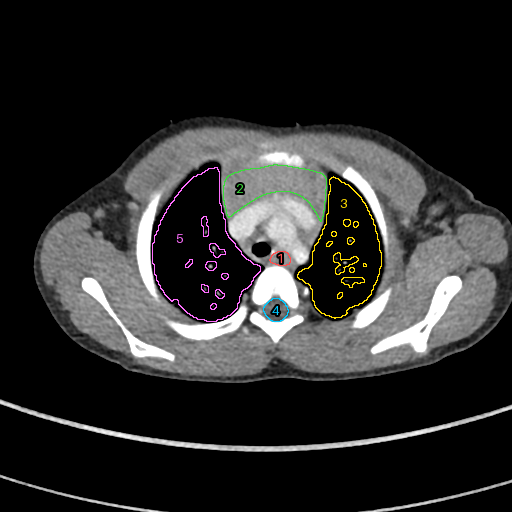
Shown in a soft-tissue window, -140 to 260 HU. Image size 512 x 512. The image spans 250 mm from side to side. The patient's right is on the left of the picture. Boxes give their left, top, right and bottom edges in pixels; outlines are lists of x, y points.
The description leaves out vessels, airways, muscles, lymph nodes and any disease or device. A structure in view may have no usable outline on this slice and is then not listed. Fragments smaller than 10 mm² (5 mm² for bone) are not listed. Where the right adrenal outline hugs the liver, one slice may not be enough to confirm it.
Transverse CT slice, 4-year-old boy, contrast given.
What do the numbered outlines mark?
1: esophagus
2: thymus
3: left lung
4: spinal canal
5: right lung
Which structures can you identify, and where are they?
Spinal canal: outline (272, 298) (279, 298) (287, 306) (287, 315) (280, 321) (270, 320) (263, 311) (264, 305). Right lung at outline (214, 167) (219, 171) (219, 202) (225, 230) (241, 253) (260, 266) (260, 271) (241, 292) (237, 308) (230, 315) (206, 321) (193, 317) (176, 299) (171, 301) (164, 294) (154, 274) (152, 243) (160, 220) (181, 188) (193, 176) with a hole (211, 243) (225, 253) (216, 257) (209, 248). Left lung at outline (333, 176) (348, 184) (365, 203) (375, 225) (381, 252) (381, 266) (371, 294) (362, 303) (350, 307) (345, 315) (335, 318) (315, 307) (310, 286) (297, 277) (299, 271) (312, 263) (314, 245) (326, 223) (329, 179) with a hole (338, 252) (341, 260) (354, 256) (358, 259) (337, 274) (335, 269) (340, 264) (333, 260) (333, 256) with a hole (344, 277) (361, 277) (364, 281) (354, 282) (350, 287) (341, 281). The thymus is at outline (273, 164) (309, 169) (325, 176) (325, 201) (321, 221) (305, 199) (289, 191) (264, 194) (231, 216) (227, 216) (223, 200) (223, 185) (226, 177) (240, 170). The esophagus is at left=269, top=251, right=290, bottom=265. Bones at outline (87, 277) (93, 278) (99, 284) (112, 311) (122, 325) (134, 337) (146, 344) (155, 346) (172, 354) (174, 357) (173, 359) (170, 360) (159, 356) (148, 355) (140, 357) (134, 355) (131, 352) (130, 345) (122, 328) (109, 314) (107, 310) (93, 296) (83, 289) (81, 284) (83, 279); outline (156, 194) (159, 194) (159, 198) (157, 201) (151, 225) (149, 242) (149, 261) (153, 285) (157, 296) (156, 298) (150, 293) (142, 279) (136, 254) (137, 236) (140, 221) (144, 212); outline (242, 306) (245, 308) (245, 315) (240, 324) (234, 330) (223, 333) (210, 339) (188, 338) (179, 333) (169, 323) (174, 322) (186, 325) (198, 325) (221, 322) (232, 316); outline (254, 312) (258, 313) (266, 320) (273, 322) (280, 322) (295, 315) (300, 315) (303, 318) (303, 320) (292, 326) (275, 342) (265, 331) (251, 321) (250, 316); outline (271, 266) (282, 268) (287, 271) (291, 276) (295, 285) (295, 291) (297, 293) (298, 299) (298, 304) (296, 307) (291, 307) (276, 293) (273, 294) (263, 304) (257, 304) (253, 300) (252, 295) (258, 278) (266, 268); left=261, top=152, right=301, bottom=165; outline (348, 167) (350, 167) (359, 174) (372, 189) (378, 201) (385, 223) (386, 242) (377, 218) (365, 195) (352, 181) (344, 177) (343, 173); outline (387, 290) (389, 290) (387, 301) (376, 318) (363, 327) (354, 327) (353, 325) (359, 312); outline (448, 276) (457, 276) (461, 280) (461, 287) (451, 298) (445, 311) (431, 328) (426, 341) (425, 350) (422, 352) (416, 351) (408, 342) (372, 353) (371, 349) (383, 339) (401, 332) (425, 318) (437, 286). Skin surface at outline (201, 115) (228, 116) (270, 124) (349, 122) (375, 128) (397, 139) (481, 200) (510, 216) (510, 312) (476, 343) (436, 363) (388, 375) (344, 381) (180, 381) (127, 370) (85, 349) (57, 323) (38, 289) (34, 274) (38, 240) (61, 209) (111, 172) (146, 137) (176, 120).